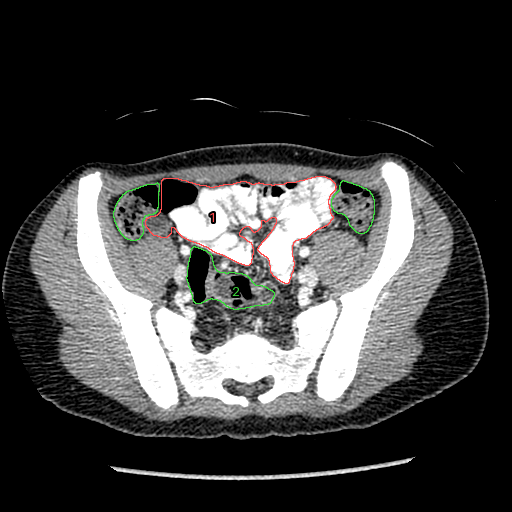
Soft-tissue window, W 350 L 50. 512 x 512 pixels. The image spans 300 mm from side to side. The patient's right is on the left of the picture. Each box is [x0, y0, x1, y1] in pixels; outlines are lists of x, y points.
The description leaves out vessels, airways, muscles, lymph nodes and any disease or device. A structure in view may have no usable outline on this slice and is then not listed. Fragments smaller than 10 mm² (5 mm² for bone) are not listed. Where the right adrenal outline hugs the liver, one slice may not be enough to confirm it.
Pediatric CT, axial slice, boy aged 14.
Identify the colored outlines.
1: small intestine
2: large intestine
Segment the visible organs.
[{"structure": "large intestine", "location": ["[113, 182, 159, 240]", "outline 193,246 209,252 218,271 245,274 256,285 262,285 272,290 274,296 271,302 238,309 230,308 219,300 211,298 201,303 195,303 186,279 190,250", "[331, 180, 374, 233]"], "area": "about 22.1 cm² on this slice"},
{"structure": "small intestine", "location": ["outline 315,176 325,176 335,183 335,190 328,200 333,218 327,225 293,243 294,266 288,283 272,275 268,259 257,250 273,228 274,217 265,222 262,220 261,227 255,232 248,226 240,231 239,234 253,247 249,265 190,241 173,227 167,237 160,237 153,235 145,225 146,218 160,211 163,178 178,178 213,187 240,181 283,184"], "area": "about 40.0 cm² on this slice"},
{"structure": "skeleton", "location": ["outline 96,172 99,172 101,180 96,208 108,261 124,289 152,304 149,309 151,324 168,361 177,391 177,401 167,408 159,406 140,384 134,360 127,348 124,321 79,258 78,186 81,178", "outline 388,162 400,166 408,178 414,238 403,263 377,295 355,373 342,393 328,401 317,393 322,352 301,390 281,393 266,403 258,397 274,386 271,374 251,382 230,377 221,381 221,386 228,393 247,400 245,406 227,404 211,396 192,396 186,391 176,365 168,355 171,351 164,346 156,313 163,307 185,318 194,328 189,333 192,349 200,354 243,334 253,334 281,350 292,350 298,345 295,333 299,329 294,320 302,312 329,300 333,300 337,308 332,324 335,326 343,307 339,298 361,287 371,277 383,253 390,222 391,195 381,169 with a hole 332,327 333,335 323,353 321,348"]},
{"structure": "outer skin contour", "location": ["outline 261,142 300,144 350,155 398,154 420,166 442,187 469,223 487,283 487,340 471,372 441,393 371,427 259,439 139,437 70,415 47,400 22,359 1,298 1,268 18,229 30,212 67,174 84,164 125,164 196,148"]}]